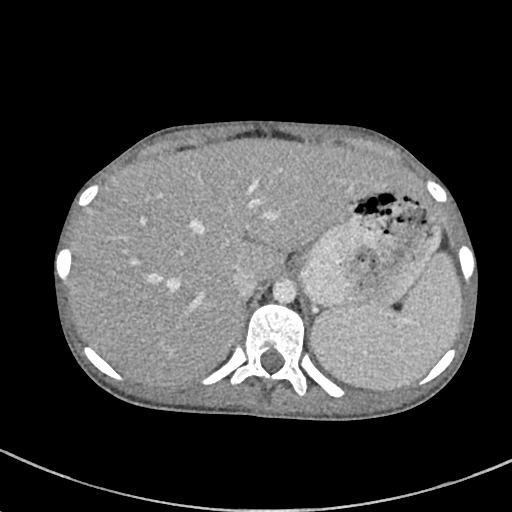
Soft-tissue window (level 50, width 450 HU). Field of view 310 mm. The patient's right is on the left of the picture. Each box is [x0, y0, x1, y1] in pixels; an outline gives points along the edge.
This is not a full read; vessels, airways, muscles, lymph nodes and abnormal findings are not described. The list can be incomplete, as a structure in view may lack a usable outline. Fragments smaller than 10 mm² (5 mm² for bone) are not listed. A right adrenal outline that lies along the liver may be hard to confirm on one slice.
Axial CT image, girl aged 15, with contrast.
Anatomy:
Liver: outline 246,137 344,147 385,158 424,184 443,212 451,235 433,209 416,195 393,188 376,188 360,193 307,241 286,253 282,277 266,280 245,268 236,269 231,274 232,286 243,309 243,327 235,344 210,370 178,385 134,381 87,344 70,313 66,289 73,265 70,237 76,218 97,197 105,181 129,166 170,152; 179.4 cm². Spinal canal: [261, 350, 283, 372]. The stomach is at outline 382,189 403,192 423,201 439,223 439,246 411,287 392,304 350,302 325,307 314,303 294,278 291,256 355,198; 46.3 cm². The spleen is at outline 441,251 448,255 454,266 462,298 459,324 449,349 424,375 397,389 359,388 329,373 310,347 310,332 316,317 331,308 349,304 383,305 401,312 404,299 432,257; 45.4 cm². Bones: [57, 249, 70, 278]; [79, 186, 97, 205]; outline 88,347 108,364 119,375 120,379 112,377 96,367 85,354 84,349; outline 269,304 284,306 297,314 302,322 303,337 297,367 305,378 304,393 300,395 288,379 275,379 271,376 249,375 239,383 232,383 231,379 236,368 217,381 205,384 203,381 225,365 238,347 245,356 245,360 238,367 248,364 246,339 251,318 257,309 with a hole 266,340 275,343 275,347 285,360 283,367 271,376 261,366 259,357 267,349 260,348; outline 306,355 314,367 343,392 340,396 336,397 330,395 302,366 302,360; outline 449,350 454,351 454,355 449,364 435,377 424,383 420,383; [427, 182, 446, 201]; [459, 246, 473, 278]. Skin surface at outline 231,120 283,120 368,128 403,147 448,189 461,213 475,253 477,299 465,355 452,377 431,397 398,413 344,421 168,411 135,405 112,395 78,363 60,323 53,271 58,238 75,196 96,173 154,132 184,124.